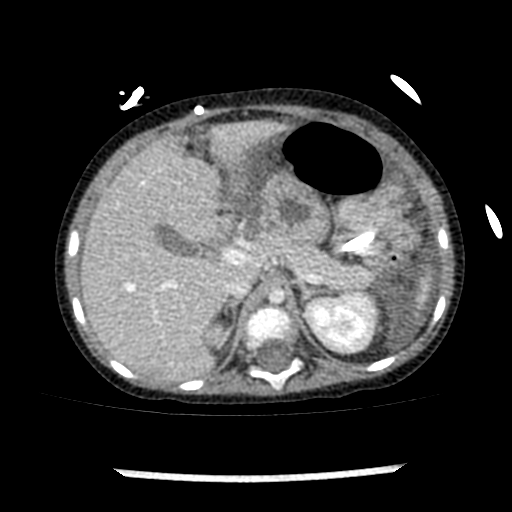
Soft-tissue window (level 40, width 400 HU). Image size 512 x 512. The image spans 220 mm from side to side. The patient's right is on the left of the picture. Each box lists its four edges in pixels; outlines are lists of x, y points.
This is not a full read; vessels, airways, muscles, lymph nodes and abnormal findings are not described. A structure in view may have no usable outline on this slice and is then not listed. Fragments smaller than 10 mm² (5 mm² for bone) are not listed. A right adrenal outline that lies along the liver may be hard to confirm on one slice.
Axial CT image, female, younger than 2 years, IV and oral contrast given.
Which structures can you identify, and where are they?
| Organ or tissue | Where |
|---|---|
| Liver | outline (260, 120) (293, 123) (295, 126) (247, 149) (248, 190) (244, 196) (230, 193) (227, 172) (221, 167) (217, 169) (219, 185) (214, 206) (214, 228) (208, 237) (197, 241) (188, 239) (162, 221) (153, 226) (155, 242) (170, 254) (201, 257) (208, 262) (222, 261) (231, 267) (248, 261) (258, 270) (258, 278) (247, 294) (237, 298) (229, 293) (218, 314) (203, 331) (203, 343) (215, 356) (216, 365) (211, 371) (181, 380) (151, 377) (130, 369) (111, 354) (94, 332) (82, 296) (84, 245) (98, 203) (122, 171) (158, 139) (185, 136) (188, 139) (184, 156) (197, 157) (212, 164) (213, 125) |
| Gallbladder | outline (159, 223) (167, 224) (186, 240) (190, 242) (197, 242) (202, 249) (201, 254) (198, 256) (186, 256) (173, 253) (163, 248) (155, 239) (155, 225) |
| Large intestine | left=194, top=132, right=207, bottom=156; outline (313, 119) (351, 130) (379, 150) (384, 171) (376, 188) (355, 195) (328, 195) (297, 178) (284, 162) (279, 145) (292, 129); left=362, top=251, right=412, bottom=270 |
| Duodenum | outline (218, 203) (227, 204) (233, 208) (235, 211) (235, 222) (229, 246) (227, 249) (219, 259) (209, 260) (203, 256) (204, 249) (201, 242) (210, 238) (215, 231) (216, 205) |
| Right kidney | left=204, top=323, right=222, bottom=345 |
| Right adrenal gland | outline (235, 301) (238, 301) (235, 322) (225, 341) (217, 349) (217, 346) (224, 336) (227, 327) (233, 320) (231, 307) (228, 307) (228, 313) (226, 316) (223, 310) (224, 306) |
| Pancreas | outline (255, 238) (288, 238) (311, 244) (343, 265) (356, 264) (365, 268) (375, 279) (371, 285) (364, 289) (330, 288) (320, 273) (298, 273) (277, 256) (259, 261) (250, 247) (250, 242) |
| Spinal canal | left=257, top=340, right=291, bottom=370 |
| Stomach | outline (283, 168) (290, 171) (299, 182) (315, 190) (324, 201) (331, 221) (330, 234) (325, 241) (315, 244) (292, 237) (275, 237) (269, 232) (269, 206) (260, 196) (260, 192) (266, 182) |
| Left adrenal gland | left=291, top=277, right=311, bottom=307 |
| Left kidney | outline (358, 291) (367, 292) (375, 301) (377, 317) (373, 335) (368, 345) (360, 351) (350, 354) (335, 352) (327, 348) (311, 330) (304, 318) (305, 308) (310, 301) (318, 297) (336, 298) (343, 293) |
| Small intestine | outline (394, 170) (407, 178) (421, 204) (423, 231) (420, 247) (412, 255) (393, 248) (364, 257) (351, 252) (336, 253) (332, 243) (340, 200) (374, 192) (385, 175) |
| Spleen | left=415, top=263, right=433, bottom=310 |
| Bones | left=70, top=232, right=77, bottom=253; left=74, top=300, right=82, bottom=319; left=113, top=362, right=130, bottom=375; left=183, top=382, right=200, bottom=389; left=248, top=308, right=288, bottom=339; outline (294, 360) (300, 362) (298, 365) (298, 369) (288, 375) (279, 384) (279, 387) (275, 387) (269, 380) (263, 377) (253, 376) (251, 374) (252, 370) (259, 370) (277, 375) (289, 369); left=372, top=358, right=395, bottom=369; left=436, top=299, right=443, bottom=318; left=440, top=232, right=445, bottom=246 |
| Skin surface | outline (279, 89) (324, 92) (366, 106) (411, 139) (441, 177) (455, 209) (464, 254) (463, 284) (443, 338) (434, 351) (401, 380) (385, 387) (364, 388) (338, 397) (316, 396) (271, 403) (187, 403) (173, 398) (148, 399) (123, 391) (102, 376) (83, 355) (64, 322) (58, 304) (56, 245) (62, 219) (78, 181) (96, 153) (117, 132) (153, 110) (189, 98) |